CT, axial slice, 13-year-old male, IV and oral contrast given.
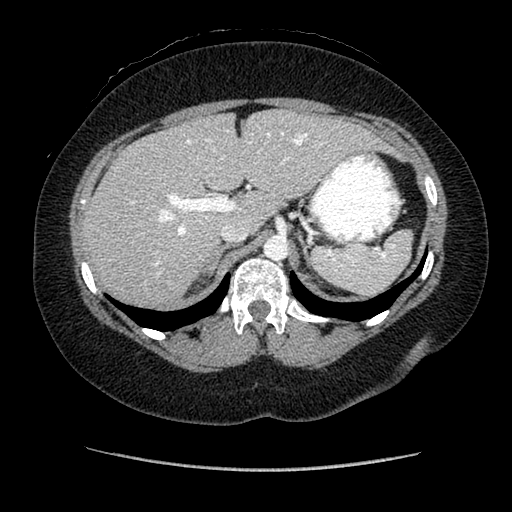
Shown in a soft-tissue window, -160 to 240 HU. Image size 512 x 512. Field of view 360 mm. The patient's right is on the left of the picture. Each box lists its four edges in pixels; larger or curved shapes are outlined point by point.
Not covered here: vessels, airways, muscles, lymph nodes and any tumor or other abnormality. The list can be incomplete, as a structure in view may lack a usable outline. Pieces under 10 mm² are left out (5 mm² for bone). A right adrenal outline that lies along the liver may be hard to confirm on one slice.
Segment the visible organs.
- Vertebral canal: left=248, top=301, right=270, bottom=318
- Right lung: outline (226, 277) (228, 278) (227, 290) (215, 310) (208, 315) (204, 315) (190, 323) (180, 325) (174, 329) (155, 329) (153, 327) (145, 327) (137, 323) (118, 306) (118, 304) (122, 304) (124, 306) (140, 308) (142, 310) (152, 310) (154, 312) (177, 312) (179, 310) (185, 310) (196, 305) (212, 294)
- Left lung: outline (292, 274) (301, 285) (314, 296) (327, 302) (336, 302) (339, 304) (367, 302) (414, 275) (414, 277) (386, 309) (370, 317) (354, 321) (332, 315) (320, 315) (311, 311) (294, 294) (290, 282)
- Liver: outline (272, 108) (355, 123) (389, 144) (406, 160) (373, 149) (354, 149) (342, 156) (308, 192) (289, 199) (255, 234) (239, 223) (221, 226) (221, 240) (210, 251) (189, 288) (173, 301) (142, 305) (111, 293) (90, 258) (85, 224) (94, 195) (120, 154) (149, 134) (223, 112) (235, 114) (235, 131) (240, 138) (244, 121) (250, 114)
- Spleen: outline (402, 229) (409, 229) (412, 232) (409, 261) (392, 282) (372, 295) (357, 293) (335, 285) (317, 273) (312, 266) (310, 255) (316, 246) (341, 248) (363, 245) (380, 254) (383, 251) (384, 241)
- Stomach: outline (356, 151) (373, 152) (385, 162) (397, 186) (401, 205) (396, 219) (377, 238) (368, 242) (338, 244) (317, 227) (307, 207) (326, 174) (344, 157)
- Right adrenal: outline (241, 242) (241, 245) (229, 247) (222, 252) (215, 269) (211, 275) (205, 275) (202, 273) (202, 270) (207, 260) (217, 246) (226, 243)
- Left adrenal: outline (298, 233) (300, 233) (303, 241) (309, 247) (306, 248) (310, 265) (309, 268) (307, 266) (303, 254) (302, 246) (298, 238)
- Bone: outline (84, 262) (89, 268) (92, 275) (94, 285) (96, 288) (94, 292) (89, 288) (82, 275) (82, 263); left=142, top=328, right=164, bottom=339; outline (255, 259) (271, 263) (282, 272) (286, 281) (285, 294) (288, 298) (288, 305) (294, 300) (303, 311) (326, 320) (303, 321) (288, 313) (286, 308) (283, 330) (278, 333) (276, 327) (266, 320) (271, 309) (269, 302) (257, 294) (247, 306) (252, 319) (245, 323) (241, 332) (238, 333) (234, 326) (232, 307) (229, 304) (224, 311) (221, 307) (225, 298) (229, 303) (232, 299) (233, 281) (238, 269) (244, 263); left=367, top=311, right=388, bottom=325; left=421, top=252, right=433, bottom=278; outline (427, 177) (430, 178) (435, 187) (437, 197) (435, 204) (430, 200) (426, 191) (425, 182)
- Body surface (skin): outline (249, 40) (297, 42) (357, 59) (391, 79) (427, 113) (458, 149) (479, 191) (489, 248) (485, 281) (473, 313) (459, 332) (398, 383) (373, 397) (309, 421) (263, 417) (224, 427) (171, 423) (136, 411) (107, 395) (82, 377) (58, 349) (34, 293) (32, 262) (36, 209) (55, 157) (95, 104) (119, 82) (140, 68) (178, 52)